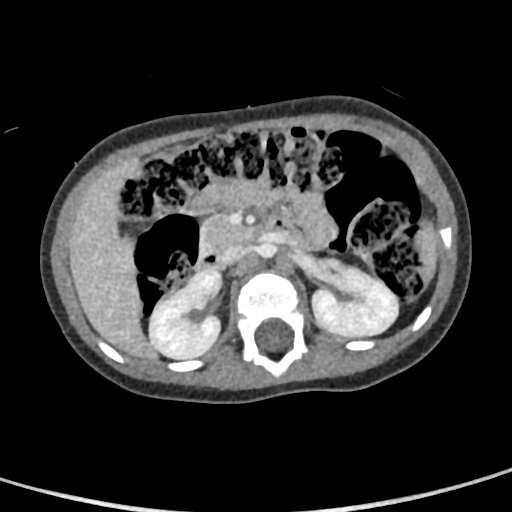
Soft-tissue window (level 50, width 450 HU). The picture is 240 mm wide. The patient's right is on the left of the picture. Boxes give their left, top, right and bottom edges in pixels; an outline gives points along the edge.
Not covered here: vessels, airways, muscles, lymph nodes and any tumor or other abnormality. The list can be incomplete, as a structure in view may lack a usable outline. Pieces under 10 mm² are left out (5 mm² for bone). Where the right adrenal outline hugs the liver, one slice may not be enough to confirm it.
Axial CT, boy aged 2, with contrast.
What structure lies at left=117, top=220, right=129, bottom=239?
Gallbladder.
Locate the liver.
Outline (132, 159) (138, 161) (138, 170) (122, 180) (115, 195) (115, 233) (119, 240) (131, 242) (137, 327) (156, 352) (157, 359) (136, 357) (122, 351) (92, 326) (78, 297) (69, 260) (74, 220) (83, 197) (103, 175).
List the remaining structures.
- Large intestine: outline (294, 125) (362, 130) (386, 142) (408, 163) (421, 184) (426, 200) (424, 221) (417, 241) (426, 284) (424, 291) (411, 303) (403, 305) (356, 256) (328, 252) (326, 247) (336, 236) (337, 229) (324, 210) (319, 191) (303, 193) (292, 185) (272, 187) (266, 180) (221, 177) (201, 189) (183, 209) (185, 214) (199, 220) (198, 271) (187, 284) (158, 303) (147, 319) (143, 319) (133, 273) (132, 240) (129, 237) (131, 222) (118, 215) (117, 195) (123, 180) (137, 174) (144, 159) (161, 150) (235, 128) (247, 128) (263, 136) (267, 128) (283, 130)
- Right kidney: outline (204, 270) (218, 272) (221, 285) (208, 298) (194, 305) (186, 316) (195, 323) (201, 322) (210, 315) (216, 316) (220, 323) (217, 338) (204, 353) (197, 357) (190, 359) (168, 357) (159, 352) (151, 342) (149, 330) (152, 315) (159, 304) (187, 286) (198, 273)
- Small intestine: outline (220, 179) (263, 181) (268, 182) (272, 189) (290, 186) (301, 194) (317, 192) (321, 197) (322, 210) (333, 222) (335, 235) (320, 251) (313, 252) (304, 249) (294, 237) (285, 232) (263, 228) (255, 214) (247, 209) (239, 208) (231, 212) (217, 207) (187, 206) (207, 186)
- Duodenum: outline (203, 224) (205, 224) (206, 226) (206, 235) (209, 242) (216, 248) (223, 248) (220, 263) (217, 266) (208, 269) (201, 268) (198, 265) (201, 245) (201, 227)
- Pancreas: left=207, top=212, right=253, bottom=246
- Stomach: left=254, top=127, right=265, bottom=134
- Spinal canal: left=255, top=319, right=293, bottom=352
- Left kidney: outline (319, 258) (337, 259) (379, 282) (397, 300) (397, 319) (379, 334) (359, 337) (343, 335) (324, 327) (312, 309) (311, 299) (315, 290) (325, 288) (344, 303) (351, 302) (355, 297) (338, 287) (323, 272) (317, 262)
- Spleen: left=420, top=223, right=435, bottom=280
- Bones: left=99, top=342, right=123, bottom=362; left=169, top=360, right=201, bottom=371; outline (261, 273) (272, 273) (286, 279) (292, 285) (297, 299) (293, 311) (298, 312) (303, 319) (301, 332) (307, 350) (277, 376) (262, 365) (254, 363) (252, 359) (249, 361) (244, 359) (245, 343) (238, 327) (239, 320) (245, 317) (238, 311) (240, 291) (253, 277) with a hole (271, 316) (280, 317) (295, 332) (293, 349) (278, 363) (260, 355) (253, 340) (255, 328) (263, 319); left=346, top=341, right=373, bottom=350; left=413, top=307, right=430, bottom=330; left=440, top=228, right=451, bottom=247
- Skin surface: outline (324, 94) (368, 100) (412, 124) (437, 147) (461, 187) (471, 228) (471, 269) (459, 310) (441, 340) (404, 371) (362, 389) (315, 390) (247, 403) (194, 403) (148, 397) (117, 385) (93, 369) (64, 336) (46, 298) (40, 273) (44, 222) (62, 181) (72, 167) (101, 140) (134, 124) (176, 114) (228, 110)